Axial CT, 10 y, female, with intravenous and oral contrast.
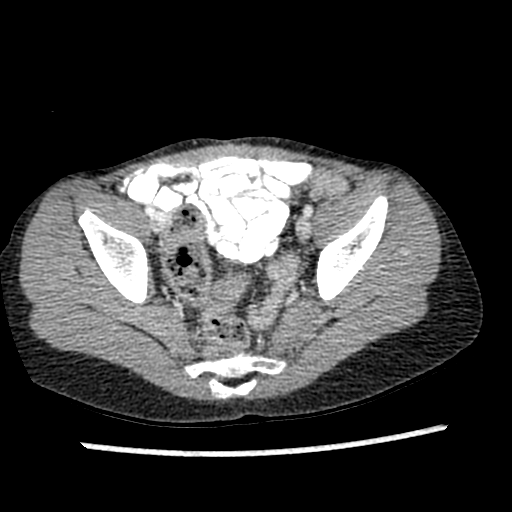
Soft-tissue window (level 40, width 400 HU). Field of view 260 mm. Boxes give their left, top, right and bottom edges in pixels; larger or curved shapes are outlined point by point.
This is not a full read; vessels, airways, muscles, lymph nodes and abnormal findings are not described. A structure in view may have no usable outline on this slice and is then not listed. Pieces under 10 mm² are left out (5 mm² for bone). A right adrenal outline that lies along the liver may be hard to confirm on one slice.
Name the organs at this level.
Small bowel, large bowel and rectum.
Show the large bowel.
Outline (180, 205) (193, 206) (201, 216) (212, 276) (216, 279) (230, 271) (245, 274) (246, 290) (233, 310) (218, 310) (203, 316) (179, 298) (165, 281) (159, 260) (158, 238) (168, 212); outline (287, 252) (299, 253) (302, 261) (301, 271) (290, 287) (275, 323) (270, 329) (261, 333) (256, 331) (247, 322) (245, 310) (254, 300) (261, 300) (270, 289) (271, 280) (265, 272) (265, 266) (268, 260); left=308, top=166, right=350, bottom=201.
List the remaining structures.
- Small bowel: outline (222, 156) (311, 164) (305, 179) (291, 187) (288, 216) (271, 255) (263, 255) (252, 262) (230, 259) (207, 242) (204, 218) (196, 205) (182, 202) (161, 211) (139, 203) (115, 188) (126, 174) (138, 168)
- Rectum: left=200, top=313, right=251, bottom=357
- Bone: outline (86, 211) (91, 212) (113, 228) (133, 237) (143, 247) (147, 261) (147, 288) (146, 296) (141, 302) (135, 302) (125, 297) (104, 274) (80, 225) (80, 217); left=187, top=356, right=283, bottom=377; outline (214, 380) (231, 389) (235, 389) (247, 382) (253, 382) (254, 385) (249, 391) (244, 394) (233, 393) (228, 396) (221, 397) (212, 389) (210, 385) (211, 382); outline (378, 197) (385, 199) (387, 210) (383, 230) (375, 248) (362, 267) (336, 295) (330, 299) (323, 298) (317, 283) (317, 268) (321, 252) (327, 245) (350, 230)
- Body surface (skin): outline (251, 136) (296, 140) (348, 156) (384, 162) (414, 178) (449, 218) (477, 281) (482, 318) (472, 342) (441, 365) (379, 395) (339, 409) (287, 418) (245, 417) (206, 423) (152, 422) (85, 405) (36, 382) (20, 354) (1, 300) (1, 245) (26, 207) (50, 185) (70, 174) (117, 164) (183, 140)